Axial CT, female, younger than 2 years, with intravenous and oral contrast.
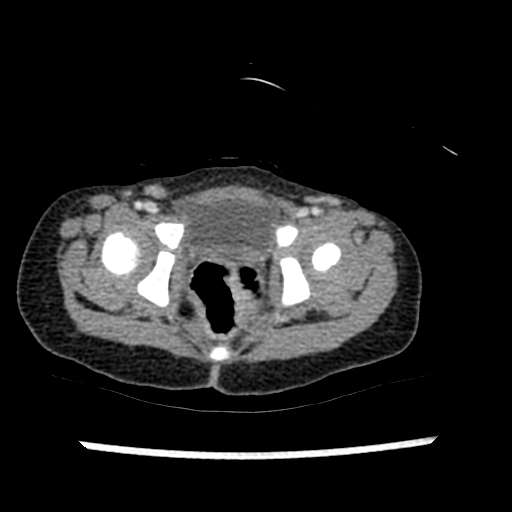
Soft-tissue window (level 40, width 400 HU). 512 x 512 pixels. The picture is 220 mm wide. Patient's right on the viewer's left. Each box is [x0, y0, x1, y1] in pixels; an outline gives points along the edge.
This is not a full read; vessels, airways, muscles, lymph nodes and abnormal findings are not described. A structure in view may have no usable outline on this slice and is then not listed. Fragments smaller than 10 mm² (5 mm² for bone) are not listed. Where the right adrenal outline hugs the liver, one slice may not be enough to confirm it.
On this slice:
- Head of the right femur: [103, 235, 131, 271]
- Bladder: outline 220,197 252,197 273,206 274,226 266,250 256,254 227,251 197,253 192,250 186,207 197,201
- Rectum: outline 204,260 247,267 257,278 259,293 253,312 235,333 224,340 216,340 209,335 188,297 188,274 195,264
- Head of the left femur: [314, 245, 338, 268]
- Remaining bones: [127, 263, 133, 270]; [130, 243, 135, 250]; outline 161,251 169,252 174,256 174,261 171,265 171,269 169,271 169,276 167,280 168,301 164,306 160,306 149,300 139,293 137,290 138,284 154,269 158,255; [155, 223, 183, 249]; [210, 346, 229, 360]; [277, 226, 297, 246]; [280, 257, 309, 304]
- Body surface (skin): outline 218,164 247,164 280,172 354,200 396,224 411,243 421,270 421,303 411,340 398,353 375,363 289,391 242,397 214,391 168,391 128,385 55,355 36,339 20,312 16,282 30,235 40,217 57,198 86,186 124,184